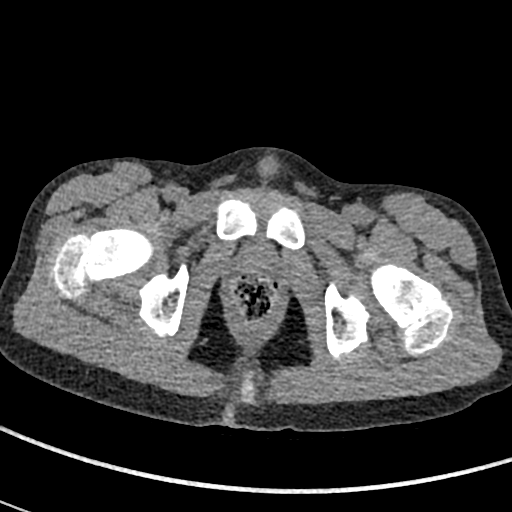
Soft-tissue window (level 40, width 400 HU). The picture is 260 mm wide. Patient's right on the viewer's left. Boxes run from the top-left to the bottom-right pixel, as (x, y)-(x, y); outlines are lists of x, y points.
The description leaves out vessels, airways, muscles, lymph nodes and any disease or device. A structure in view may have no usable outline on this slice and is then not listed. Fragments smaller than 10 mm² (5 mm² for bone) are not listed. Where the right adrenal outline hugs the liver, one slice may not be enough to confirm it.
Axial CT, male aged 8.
Anatomy:
Right proximal femur: outline (110, 229) (134, 229) (140, 232) (153, 248) (152, 257) (143, 267) (126, 275) (103, 280) (86, 278) (85, 295) (77, 300) (67, 299) (54, 281) (53, 266) (58, 250) (73, 235) (88, 235)
Rectum: outline (248, 267) (267, 271) (285, 282) (281, 312) (270, 331) (254, 345) (246, 345) (235, 333) (226, 311) (223, 295) (226, 278) (232, 272)
Urinary bladder: outline (251, 239) (268, 240) (275, 247) (278, 253) (267, 254) (242, 251) (244, 244)
Left proximal femur: outline (385, 263) (402, 266) (438, 288) (442, 298) (451, 308) (453, 317) (445, 338) (433, 349) (418, 354) (408, 353) (404, 348) (404, 330) (377, 300) (370, 279) (373, 270)
Other bones: outline (182, 265) (185, 266) (187, 271) (188, 281) (179, 324) (177, 330) (172, 335) (167, 333) (159, 335) (139, 314) (142, 303) (140, 290) (157, 275) (163, 274) (168, 279) (172, 279); outline (228, 200) (238, 200) (245, 203) (254, 213) (256, 228) (253, 234) (244, 234) (234, 239) (223, 239) (218, 235) (218, 208) (222, 203); outline (282, 208) (286, 208) (288, 210) (293, 211) (301, 224) (304, 233) (304, 242) (298, 248) (293, 249) (287, 247) (276, 239) (268, 237) (266, 234) (269, 220) (276, 212); outline (331, 284) (335, 286) (342, 298) (347, 299) (351, 296) (356, 298) (368, 314) (365, 323) (367, 339) (350, 351) (342, 352) (337, 357) (330, 353) (326, 341) (325, 293)
Outer skin contour: outline (252, 147) (287, 150) (328, 175) (347, 182) (398, 184) (435, 192) (466, 209) (481, 228) (503, 287) (510, 297) (510, 388) (459, 412) (416, 423) (326, 433) (264, 432) (189, 426) (143, 417) (53, 387) (1, 359) (1, 276) (12, 262) (22, 224) (32, 202) (52, 179) (78, 164) (105, 158) (133, 157) (192, 164)